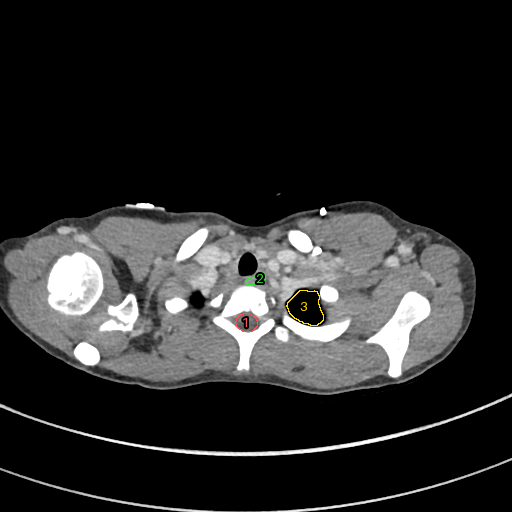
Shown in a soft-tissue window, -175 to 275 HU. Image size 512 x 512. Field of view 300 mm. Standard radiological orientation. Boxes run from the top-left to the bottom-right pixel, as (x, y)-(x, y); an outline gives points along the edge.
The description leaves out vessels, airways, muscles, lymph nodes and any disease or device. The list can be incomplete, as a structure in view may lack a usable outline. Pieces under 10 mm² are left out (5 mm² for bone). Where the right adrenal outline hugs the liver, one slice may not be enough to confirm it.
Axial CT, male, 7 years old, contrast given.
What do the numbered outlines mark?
1: spinal canal
2: esophagus
3: left lung
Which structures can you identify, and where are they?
- Spinal canal: (235, 313)-(257, 331)
- Right lung: (191, 293)-(203, 307)
- Left lung: (286, 290)-(323, 325)
- Esophagus: (245, 272)-(265, 284)
- Bones: outline (76, 252) (85, 254) (96, 263) (101, 272) (103, 287) (97, 300) (85, 313) (66, 314) (49, 304) (48, 278) (52, 268) (61, 257) (65, 255) (71, 256); (74, 342)-(99, 365); outline (129, 294) (133, 295) (135, 298) (138, 314) (132, 325) (132, 328) (130, 330) (125, 331) (101, 331) (100, 326) (110, 319) (114, 320) (117, 323) (121, 322) (116, 316) (108, 313) (108, 307) (119, 305); (165, 297)-(186, 313); outline (203, 228) (207, 230) (207, 235) (203, 243) (190, 256) (184, 259) (177, 260) (177, 254) (184, 241) (192, 234); (210, 294)-(222, 306); outline (242, 286) (252, 286) (264, 292) (268, 310) (261, 316) (256, 315) (251, 310) (244, 310) (228, 316) (226, 319) (244, 332) (256, 330) (268, 319) (272, 319) (274, 324) (253, 345) (249, 356) (249, 367) (239, 370) (237, 366) (240, 359) (240, 347) (237, 340) (230, 333) (217, 325) (213, 319) (222, 313) (233, 292); (276, 327)-(288, 341); outline (284, 316) (288, 316) (300, 324) (310, 327) (320, 327) (336, 322) (342, 322) (347, 319) (349, 320) (349, 323) (347, 327) (337, 337) (329, 341) (320, 341) (314, 339) (307, 339) (294, 332) (284, 324); (288, 230)-(312, 252); (320, 285)-(338, 302); outline (410, 291) (416, 292) (424, 297) (429, 304) (430, 311) (426, 317) (411, 328) (408, 346) (401, 361) (401, 372) (394, 377) (388, 373) (389, 358) (386, 351) (378, 343) (368, 342) (367, 340) (375, 335) (389, 321) (402, 298)
- Skin surface: outline (349, 201) (380, 204) (411, 222) (442, 234) (468, 256) (473, 266) (475, 299) (465, 332) (440, 362) (405, 383) (335, 395) (315, 395) (276, 385) (234, 381) (152, 389) (104, 379) (67, 364) (37, 345) (1, 313) (1, 240) (29, 234) (61, 219) (126, 204) (152, 204) (174, 211) (212, 212) (243, 224) (261, 225) (296, 212)